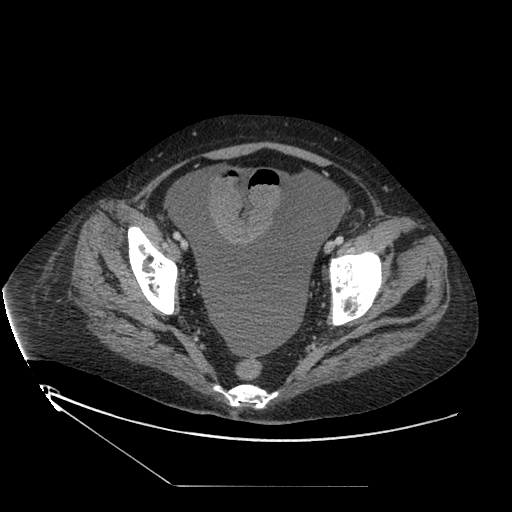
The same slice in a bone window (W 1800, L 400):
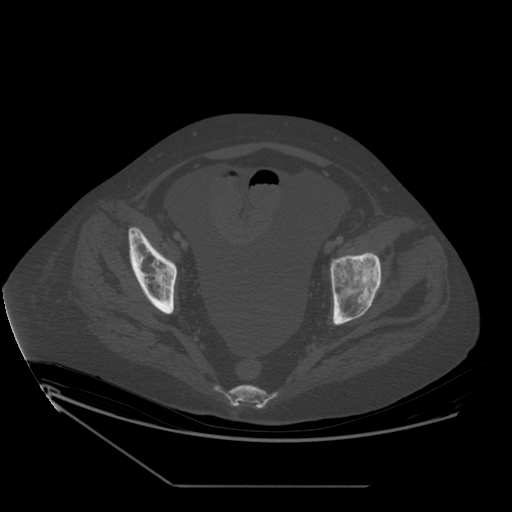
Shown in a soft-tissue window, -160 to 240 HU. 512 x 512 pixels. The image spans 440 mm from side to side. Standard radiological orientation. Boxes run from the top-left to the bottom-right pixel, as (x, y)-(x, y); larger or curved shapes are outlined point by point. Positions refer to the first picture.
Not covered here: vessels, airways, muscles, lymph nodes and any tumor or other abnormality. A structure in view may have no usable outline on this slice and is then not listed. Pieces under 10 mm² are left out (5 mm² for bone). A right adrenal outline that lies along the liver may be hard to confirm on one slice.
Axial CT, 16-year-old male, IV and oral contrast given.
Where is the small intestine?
Outline (222, 164) (237, 168) (240, 174) (239, 193) (244, 201) (246, 179) (254, 168) (274, 168) (282, 181) (284, 198) (276, 217) (262, 235) (246, 245) (234, 245) (224, 240) (215, 230) (206, 210) (208, 177) (215, 167); 36.2 cm².
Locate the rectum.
Outline (245, 359) (255, 359) (261, 364) (260, 372) (249, 381) (241, 379) (235, 372) (235, 367) (237, 363); 3.5 cm².
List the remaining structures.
- Bones: outline (132, 226) (137, 226) (177, 268) (174, 288) (174, 310) (170, 314) (161, 312) (150, 303) (135, 278) (129, 259) (128, 243) (128, 230); outline (244, 384) (255, 386) (264, 390) (269, 395) (274, 392) (277, 392) (277, 395) (270, 399) (261, 408) (255, 407) (256, 403) (251, 401) (240, 401) (239, 405) (233, 406) (230, 404) (230, 401) (222, 392) (214, 389) (214, 386) (217, 385) (226, 393) (232, 388); outline (364, 251) (372, 251) (379, 258) (382, 282) (372, 304) (362, 315) (343, 324) (335, 325) (331, 318) (330, 263) (332, 259) (340, 256)
- Skin surface: outline (228, 114) (290, 116) (325, 124) (358, 142) (393, 175) (448, 240) (473, 286) (479, 325) (475, 342) (463, 359) (437, 379) (383, 407) (353, 415) (262, 427) (166, 407) (94, 375) (54, 363) (30, 361) (23, 355) (8, 320) (2, 288) (24, 255) (81, 198) (163, 139) (195, 122)